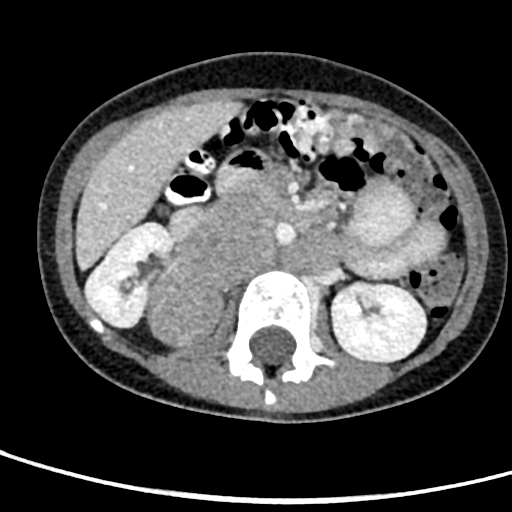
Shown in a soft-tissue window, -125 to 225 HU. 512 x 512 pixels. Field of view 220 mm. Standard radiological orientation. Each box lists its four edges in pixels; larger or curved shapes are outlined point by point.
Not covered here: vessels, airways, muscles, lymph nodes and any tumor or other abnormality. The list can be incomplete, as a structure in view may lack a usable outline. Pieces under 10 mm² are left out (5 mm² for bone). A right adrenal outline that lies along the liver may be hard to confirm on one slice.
Transverse CT slice, girl, 6 years old, contrast given.
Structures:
Spinal canal: left=250, top=327, right=294, bottom=360
Liver: outline (217, 101) (237, 102) (242, 107) (183, 156) (144, 213) (88, 267) (81, 269) (76, 255) (80, 204) (88, 180) (105, 155) (130, 131) (152, 116) (173, 108)
Pancreas: left=280, top=166, right=292, bottom=182
Duodenum: outline (241, 149) (255, 149) (263, 152) (273, 166) (277, 188) (284, 202) (301, 210) (317, 211) (317, 219) (310, 222) (287, 220) (250, 192) (217, 195) (214, 183) (220, 166) (229, 155)
Small intestine: outline (329, 155) (353, 158) (372, 176) (396, 182) (404, 190) (415, 216) (434, 222) (446, 232) (443, 250) (395, 277) (375, 279) (348, 268) (342, 260) (340, 234) (342, 226) (350, 220) (350, 201) (315, 171) (316, 164)
Large intestine: outline (195, 149) (208, 152) (214, 161) (214, 167) (207, 176) (210, 190) (209, 196) (200, 202) (173, 206) (170, 209) (169, 215) (166, 217) (157, 215) (154, 207) (155, 204) (165, 199) (164, 188) (166, 183) (181, 165) (185, 157); outline (261, 99) (295, 99) (332, 106) (403, 129) (428, 153) (433, 166) (447, 181) (459, 209) (457, 226) (449, 231) (432, 219) (415, 213) (408, 194) (394, 178) (371, 171) (351, 155) (329, 151) (319, 154) (307, 164) (287, 155) (265, 133) (249, 134) (239, 143) (225, 144) (220, 133) (223, 127) (253, 101); outline (448, 253) (454, 253) (461, 257) (463, 271) (449, 311) (443, 318) (434, 320) (408, 284) (406, 274) (409, 270) (426, 260)
Right kidney: outline (147, 223) (164, 227) (171, 237) (172, 248) (164, 258) (150, 253) (145, 262) (137, 262) (139, 278) (145, 277) (155, 268) (160, 271) (149, 285) (145, 305) (137, 321) (126, 327) (116, 326) (105, 320) (89, 303) (85, 294) (86, 282) (119, 240) (137, 226)
Left kidney: outline (355, 282) (396, 286) (408, 292) (420, 304) (426, 317) (425, 331) (409, 354) (391, 362) (371, 362) (355, 357) (339, 343) (333, 328) (332, 302) (341, 289)
Bones: outline (273, 271) (290, 274) (302, 283) (310, 315) (310, 347) (316, 355) (333, 362) (332, 365) (316, 364) (305, 381) (282, 379) (286, 372) (296, 368) (292, 361) (296, 340) (289, 330) (274, 323) (260, 327) (248, 340) (251, 354) (248, 362) (261, 371) (262, 383) (243, 380) (230, 371) (227, 354) (238, 330) (240, 304) (244, 294) (253, 279)
Skin surface: outline (249, 51) (308, 54) (385, 78) (445, 116) (466, 139) (485, 168) (510, 232) (507, 237) (510, 288) (494, 330) (481, 352) (462, 373) (441, 388) (388, 409) (333, 421) (281, 424) (233, 419) (165, 405) (115, 385) (90, 368) (58, 329) (42, 286) (36, 230) (43, 183) (63, 142) (95, 108) (144, 80) (201, 60)